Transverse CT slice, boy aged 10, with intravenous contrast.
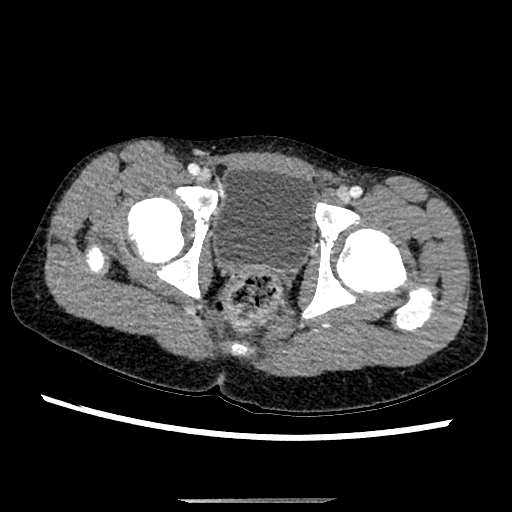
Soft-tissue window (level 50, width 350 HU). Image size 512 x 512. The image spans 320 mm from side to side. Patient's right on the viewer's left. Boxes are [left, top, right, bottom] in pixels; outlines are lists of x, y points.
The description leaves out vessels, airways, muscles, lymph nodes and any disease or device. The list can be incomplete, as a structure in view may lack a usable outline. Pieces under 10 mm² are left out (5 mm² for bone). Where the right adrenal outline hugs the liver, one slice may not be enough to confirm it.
On this slice:
- Urinary bladder: outline 232,166 288,172 313,183 313,242 306,260 295,273 281,275 259,267 227,269 217,264 212,241 213,222 222,176
- Rectum: outline 245,269 262,269 275,273 281,280 284,298 278,312 268,324 254,331 239,332 225,325 218,318 213,308 213,299 219,287 229,276
- Right femoral head: [86, 246, 103, 271]; outline 155,197 165,198 178,207 182,216 180,232 184,242 174,257 161,262 147,262 141,257 137,246 128,235 127,215 137,202
- Left femoral head: outline 368,228 386,234 396,246 406,275 405,282 399,287 379,293 357,292 348,287 339,277 336,263 347,237 357,230; [395, 287, 433, 330]
- Other bones: outline 182,186 199,186 214,190 218,195 214,210 208,219 203,221 204,224 207,224 207,230 198,259 199,297 188,295 163,280 157,274 163,266 183,257 194,242 196,223 194,213 175,192; [232, 344, 246, 353]; outline 319,202 345,208 359,217 356,220 357,223 354,222 340,231 332,241 333,245 329,260 332,275 355,298 355,301 306,318 303,314 313,299 317,285 321,251 320,242 323,241 325,244 327,242 315,220 316,205
- Skin surface: outline 145,136 183,140 277,136 308,144 358,164 404,172 437,187 460,208 473,235 487,321 487,340 481,356 456,375 395,401 348,411 286,413 230,399 216,384 206,391 178,391 146,383 94,363 32,332 20,322 13,310 11,286 18,264 50,200 69,172 85,157 106,146